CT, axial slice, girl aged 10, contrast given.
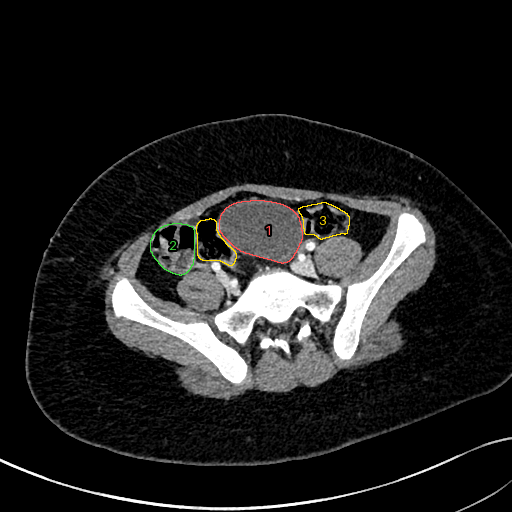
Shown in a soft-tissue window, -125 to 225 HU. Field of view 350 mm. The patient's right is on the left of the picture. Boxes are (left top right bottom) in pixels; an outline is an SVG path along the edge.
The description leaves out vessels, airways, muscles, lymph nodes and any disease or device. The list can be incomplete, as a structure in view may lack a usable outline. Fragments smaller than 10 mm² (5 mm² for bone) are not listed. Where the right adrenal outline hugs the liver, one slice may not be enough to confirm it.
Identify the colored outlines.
1: urinary bladder
2: small intestine
3: large intestine
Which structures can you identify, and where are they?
Small intestine: outline M172 223L187 224L194 229L193 264L186 273L181 275L164 269L150 251V240L154 232L160 227Z; about 8.9 cm² on this slice
Large intestine: outline M209 218L216 221V229L218 233L236 253V258L232 265H228L219 260H202L197 255L196 225L200 220Z; outline M321 202L331 204L347 213L349 216L347 233H341L322 239L313 234L304 233L303 220L298 211V208Z; about 12.6 cm² on this slice
Urinary bladder: outline M250 200L283 204L299 217L302 239L289 261L281 263L240 251L220 232L219 219L224 209L233 203Z; about 19.1 cm² on this slice
Skeleton: outline M122 279L127 280L140 298L160 315L185 324L200 322L207 324L217 339L234 350L244 361L247 367L244 378L238 383L233 382L226 378L211 360L181 338L123 315H117L112 303V294L117 283Z; outline M276 272H286L311 284L338 286L341 289L340 298L328 319L323 321L315 317L307 307L299 305L282 321L275 322L263 315L258 316L243 342L226 331H221L215 322L216 316L236 303L256 278Z; (261 338 288 351); (298 325 309 339); outline M404 213L412 215L421 224L425 239L410 252L378 288L363 317L357 344L352 355L342 358L334 349V337L346 309L348 287L369 279L379 269L390 252L396 236L398 220Z
Outer skin contour: outline M255 114H286L324 122L411 152L443 173L510 238V380L481 397L393 433L310 459L266 467H190L149 463L75 440L40 409L25 373L34 285L52 236L85 189L130 152L192 126Z